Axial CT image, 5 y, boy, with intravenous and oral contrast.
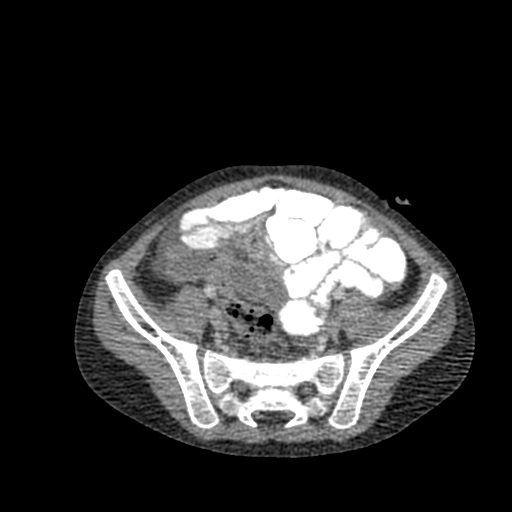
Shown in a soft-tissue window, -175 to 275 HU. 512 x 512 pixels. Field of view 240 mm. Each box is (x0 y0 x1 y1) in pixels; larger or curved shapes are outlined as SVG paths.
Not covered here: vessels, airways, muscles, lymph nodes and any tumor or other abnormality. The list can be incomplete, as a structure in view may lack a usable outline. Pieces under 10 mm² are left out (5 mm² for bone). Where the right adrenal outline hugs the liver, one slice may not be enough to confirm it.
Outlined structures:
The small intestine is at outline M272 181L353 206L381 221L396 237L407 258L408 271L402 288L384 297L344 288L317 333L290 336L277 314L262 303L213 296L196 287L168 283L155 275L151 264L154 242L173 218L186 210L215 204Z; about 54.4 cm² on this slice. Large intestine at outline M223 298L255 302L267 307L275 315L283 330L287 342L285 351L282 353H271L247 345L239 340L230 331L218 309V303Z; about 5.6 cm² on this slice. Skeleton: outline M115 269L120 271L139 305L164 332L177 340L197 346L195 352L199 372L218 420L213 426L200 427L191 420L184 394L169 362L162 352L123 316L105 278Z; outline M208 350L239 360L272 364L340 354L344 362L343 374L335 389L328 394L322 393L312 380L290 386L291 394L303 406L312 398L323 402L326 411L322 415H311L304 423L286 427L296 415L293 411L255 409L250 414L256 424L253 427L237 415L228 413L220 400L224 395L232 394L243 404L260 388L239 378L219 393L212 391L204 377L203 358Z; outline M432 274H437L446 284L433 312L418 330L392 348L380 362L365 391L355 423L344 428L335 427L329 419L350 370V352L372 344L389 333L416 304Z. Outer skin contour at outline M247 164L317 165L351 176L370 188L387 206L408 218L442 251L455 269L473 319L471 363L459 386L444 401L393 436L360 449L310 457H249L218 453L182 443L138 423L102 400L82 376L74 348L76 313L84 286L102 255L139 219L178 189L215 170Z.